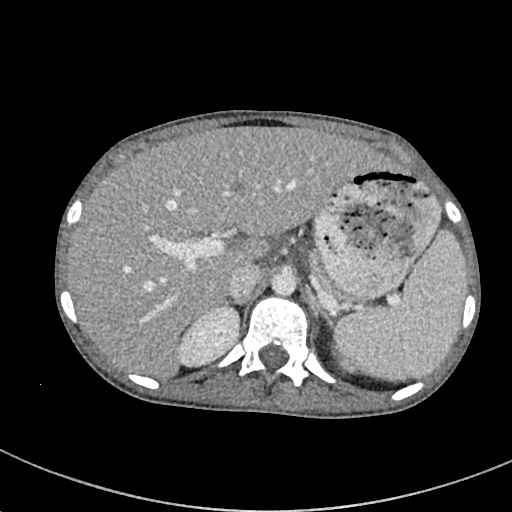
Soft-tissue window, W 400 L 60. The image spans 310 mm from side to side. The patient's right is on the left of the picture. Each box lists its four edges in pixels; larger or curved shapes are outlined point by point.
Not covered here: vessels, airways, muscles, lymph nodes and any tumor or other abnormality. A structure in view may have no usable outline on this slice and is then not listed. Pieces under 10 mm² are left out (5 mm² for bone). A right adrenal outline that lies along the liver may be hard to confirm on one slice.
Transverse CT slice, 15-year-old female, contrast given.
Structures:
Liver at outline (230, 127) (295, 128) (348, 136) (375, 146) (411, 172) (372, 168) (336, 179) (309, 221) (285, 233) (261, 259) (240, 264) (225, 283) (226, 302) (206, 310) (181, 331) (175, 345) (177, 371) (172, 377) (159, 381) (145, 373) (129, 373) (104, 355) (80, 324) (67, 285) (71, 235) (93, 191) (122, 163) (173, 138). Right kidney: outline (218, 307) (232, 308) (239, 316) (239, 329) (235, 342) (226, 352) (203, 364) (188, 366) (181, 363) (178, 359) (178, 347) (182, 336) (198, 318). Right adrenal gland: left=231, top=296, right=249, bottom=304. Spinal canal: left=264, top=350, right=281, bottom=367. Left adrenal gland: outline (305, 284) (307, 284) (310, 287) (318, 305) (334, 323) (332, 326) (328, 323) (317, 307) (315, 309) (317, 311) (318, 321) (316, 321) (306, 292). The pancreas is at outline (312, 251) (316, 253) (320, 267) (324, 275) (334, 287) (344, 293) (356, 296) (362, 300) (339, 300) (331, 293) (326, 291) (322, 287) (316, 274) (311, 267) (309, 254). The stomach is at outline (378, 170) (407, 174) (426, 183) (439, 200) (441, 219) (398, 286) (377, 297) (365, 299) (340, 288) (328, 277) (314, 243) (313, 224) (335, 182) (352, 174). Left kidney at outline (332, 348) (335, 349) (341, 356) (351, 363) (359, 371) (359, 373) (356, 374) (349, 372) (341, 367) (335, 361) (332, 355). The spleen is at outline (445, 229) (457, 239) (467, 269) (467, 287) (457, 339) (442, 361) (421, 377) (394, 380) (364, 373) (334, 345) (336, 322) (364, 308) (399, 305) (404, 300) (404, 286) (409, 273) (438, 233). The bones are at outline (64, 292) (67, 292) (70, 295) (74, 308) (75, 321) (72, 320) (66, 314) (61, 304) (61, 295); left=67, top=201, right=81, bottom=222; left=129, top=375, right=158, bottom=388; outline (268, 298) (287, 300) (301, 309) (306, 320) (307, 353) (315, 356) (333, 382) (328, 382) (312, 372) (304, 360) (301, 366) (307, 375) (302, 378) (299, 385) (295, 385) (288, 375) (278, 371) (287, 363) (289, 354) (282, 345) (275, 342) (268, 342) (258, 350) (263, 368) (241, 375) (244, 353) (227, 365) (219, 365) (237, 344) (243, 346) (254, 308); left=392, top=383, right=422, bottom=400; left=446, top=202, right=460, bottom=221; outline (468, 296) (471, 296) (473, 298) (475, 308) (471, 320) (466, 326) (464, 326) (463, 311) (465, 307) (465, 301). The skin surface is at outline (223, 110) (310, 112) (389, 130) (405, 139) (456, 197) (469, 222) (477, 254) (481, 289) (479, 315) (458, 364) (446, 380) (422, 401) (393, 413) (343, 419) (164, 405) (138, 399) (118, 389) (81, 355) (60, 317) (54, 292) (58, 228) (73, 192) (93, 165) (122, 139) (165, 122).